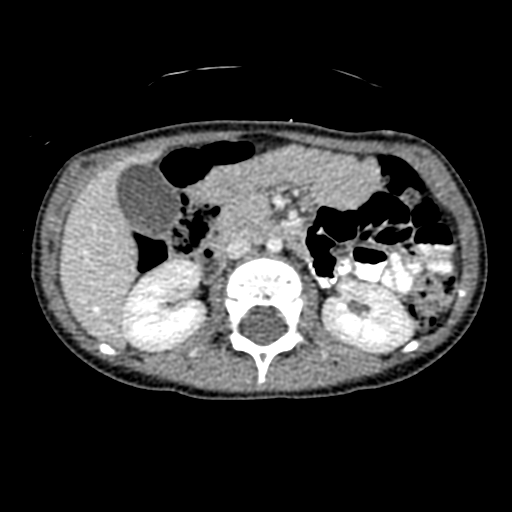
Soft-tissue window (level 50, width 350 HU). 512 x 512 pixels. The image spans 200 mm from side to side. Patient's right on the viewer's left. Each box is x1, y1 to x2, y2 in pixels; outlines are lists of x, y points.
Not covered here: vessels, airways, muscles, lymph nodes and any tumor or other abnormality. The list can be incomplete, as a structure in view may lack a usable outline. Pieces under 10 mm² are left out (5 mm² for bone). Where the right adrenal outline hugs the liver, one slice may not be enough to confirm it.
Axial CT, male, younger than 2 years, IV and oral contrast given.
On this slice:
The liver is at outline [154, 150, 160, 154, 151, 159, 126, 163, 113, 181, 115, 204, 136, 250, 135, 270, 120, 308, 120, 331, 125, 343, 125, 347, 120, 349, 90, 335, 73, 316, 61, 284, 61, 240, 74, 201, 95, 174, 122, 158]. The gallbladder is at outline [137, 162, 151, 164, 176, 193, 178, 215, 174, 223, 163, 233, 146, 233, 133, 227, 126, 222, 118, 206, 115, 194, 117, 176, 124, 166]. Right kidney: outline [176, 258, 200, 264, 202, 277, 193, 291, 178, 291, 169, 295, 163, 307, 173, 311, 188, 301, 200, 300, 205, 307, 204, 321, 190, 338, 169, 349, 138, 349, 126, 340, 122, 330, 122, 313, 128, 294, 146, 273]. Large intestine: outline [178, 190, 188, 192, 197, 204, 215, 202, 221, 205, 220, 236, 202, 244, 196, 252, 195, 259, 173, 257, 160, 262, 144, 273, 137, 274, 138, 249, 129, 228, 150, 236, 167, 233, 180, 216]; outline [454, 270, 457, 274, 457, 289, 449, 309, 434, 329, 420, 333, 413, 317, 405, 306, 407, 297, 423, 272, 430, 271, 438, 276, 446, 276]. The small intestine is at outline [230, 138, 252, 140, 261, 151, 292, 143, 352, 154, 390, 152, 403, 156, 430, 187, 449, 221, 454, 236, 455, 267, 443, 274, 423, 269, 404, 298, 384, 285, 355, 275, 343, 276, 329, 288, 323, 288, 291, 249, 295, 230, 309, 213, 302, 190, 276, 189, 270, 196, 272, 218, 244, 217, 224, 226, 224, 205, 221, 202, 196, 201, 189, 190, 175, 187, 158, 167, 158, 161, 171, 150]. The duodenum is at outline [247, 218, 266, 226, 283, 227, 290, 233, 292, 241, 286, 242, 279, 237, 269, 237, 257, 244, 244, 235, 238, 235, 232, 238, 226, 246, 226, 263, 222, 270, 209, 283, 205, 283, 203, 279, 204, 267, 197, 258, 199, 250, 203, 246, 218, 240, 226, 228, 235, 222]. Spinal canal: outline [256, 305, 269, 305, 276, 308, 282, 313, 287, 322, 287, 331, 275, 341, 266, 345, 260, 345, 254, 342, 244, 336, 240, 330, 240, 319, 248, 309]. Left kidney: outline [345, 278, 357, 278, 389, 290, 414, 324, 411, 336, 391, 350, 371, 353, 355, 349, 330, 335, 321, 319, 322, 306, 329, 296, 336, 297, 356, 314, 365, 315, 369, 310, 366, 304, 343, 295, 335, 288]. Bones: x1=102 y1=346 x2=110 y2=351; outline [260, 258, 280, 261, 293, 269, 301, 285, 298, 297, 302, 301, 295, 324, 295, 332, 301, 339, 290, 349, 278, 352, 271, 359, 262, 382, 258, 380, 259, 370, 253, 356, 246, 351, 235, 349, 232, 344, 230, 336, 234, 329, 225, 303, 227, 299, 237, 300, 227, 292, 230, 276, 241, 265] with a hole [257, 303, 277, 307, 290, 326, 286, 334, 267, 346, 256, 345, 235, 330, 239, 319]; x1=407 y1=343 x2=415 y2=349. The skin surface is at outline [246, 120, 288, 120, 347, 130, 402, 132, 429, 143, 452, 165, 469, 191, 481, 219, 487, 250, 487, 275, 473, 320, 440, 358, 396, 383, 336, 396, 209, 400, 143, 389, 112, 379, 81, 360, 60, 340, 38, 303, 31, 276, 30, 247, 44, 194, 63, 164, 85, 148, 136, 132, 188, 122].